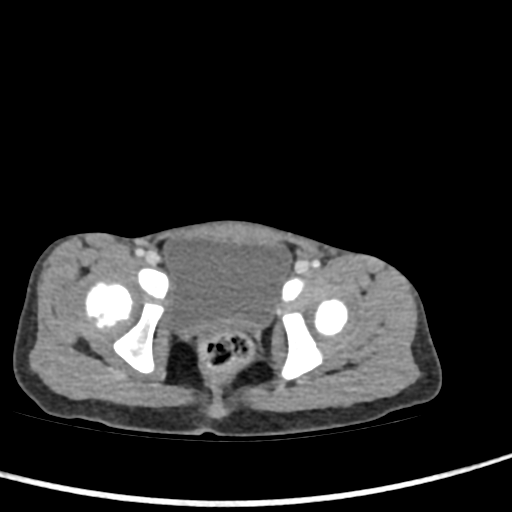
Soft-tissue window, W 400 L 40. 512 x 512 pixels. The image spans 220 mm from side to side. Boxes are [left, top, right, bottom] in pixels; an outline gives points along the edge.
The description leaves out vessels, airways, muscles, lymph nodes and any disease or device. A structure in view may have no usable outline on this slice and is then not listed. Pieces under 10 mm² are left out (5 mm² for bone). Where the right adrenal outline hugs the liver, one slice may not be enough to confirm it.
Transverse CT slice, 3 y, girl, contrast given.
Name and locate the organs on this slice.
[{"structure": "head of the right femur", "location": ["[86, 282, 131, 327]"]},
{"structure": "bladder", "location": ["outline 184,236 267,241 287,248 290,265 279,287 273,315 266,324 224,321 183,332 170,329 171,281 164,248 169,240"]},
{"structure": "rectum", "location": ["[200, 331, 255, 375]"]},
{"structure": "uterus with cervix", "location": ["[201, 323, 232, 334]"]},
{"structure": "head of the left femur", "location": ["[315, 300, 347, 333]"]},
{"structure": "remaining bones", "location": ["outline 147,303 161,306 163,310 155,324 152,334 151,351 153,369 145,373 134,368 119,355 114,349 114,344 138,323 144,306", "[138, 268, 168, 298]", "[282, 279, 303, 301]", "[282, 313, 321, 379]"]},
{"structure": "body surface (skin)", "location": ["outline 218,220 272,226 376,257 398,270 414,287 425,312 440,367 440,382 434,395 415,407 365,423 263,439 135,433 54,416 27,396 14,372 14,340 32,270 50,245 79,233 141,235"]}]